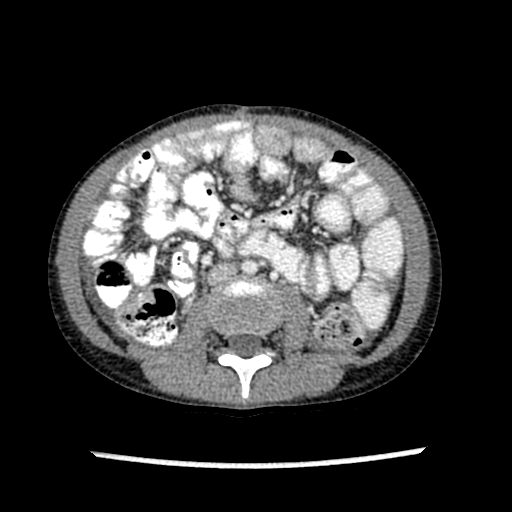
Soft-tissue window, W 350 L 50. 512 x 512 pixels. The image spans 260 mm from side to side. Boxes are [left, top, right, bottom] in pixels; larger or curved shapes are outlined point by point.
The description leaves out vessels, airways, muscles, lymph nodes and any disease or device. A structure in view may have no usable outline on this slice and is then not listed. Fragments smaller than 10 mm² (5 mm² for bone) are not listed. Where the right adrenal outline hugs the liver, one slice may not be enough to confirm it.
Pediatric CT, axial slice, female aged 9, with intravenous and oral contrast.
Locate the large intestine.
Outline 107,259 120,262 129,279 139,289 160,283 173,291 178,307 178,327 170,344 154,346 132,337 118,324 117,311 98,298 92,273 98,264; [315, 304, 365, 349].
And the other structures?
- Small intestine: outline 222,120 262,123 334,144 352,154 382,191 390,205 387,215 401,232 403,262 390,309 378,331 372,329 352,307 349,290 341,290 334,285 324,299 314,300 288,281 262,255 220,258 211,242 187,230 159,239 149,237 139,222 146,182 129,201 127,241 112,253 156,246 154,280 138,286 126,265 114,256 94,264 86,259 83,237 89,220 133,157 154,142 with a hole 291,150 298,158 316,164 316,172 326,184 314,209 314,217 320,226 335,234 345,234 352,221 357,220 365,228 360,242 338,243 329,250 328,260 321,253 311,256 280,236 297,229 303,206 301,190 280,206 246,218 222,205 214,190 213,177 205,169 219,158 231,175 229,193 247,204 257,205 263,201 263,195 249,170 250,166 256,162 267,178 288,175 291,167 285,157; [168, 238, 202, 297]
- Skeleton: outline 228,353 245,360 260,354 265,354 271,360 269,364 258,368 252,374 248,385 247,397 243,397 242,395 242,383 236,370 232,366 222,365 218,361 218,358 220,356; [230, 281, 261, 294]
- Outer skin contour: outline 221,103 288,106 338,122 390,156 419,192 439,243 439,307 431,333 418,356 387,384 351,399 298,407 235,410 182,405 149,397 115,383 81,359 64,338 50,302 48,253 56,219 75,184 102,155 139,130 184,110